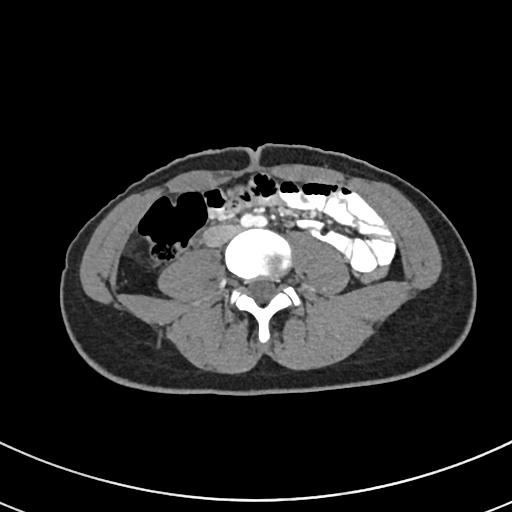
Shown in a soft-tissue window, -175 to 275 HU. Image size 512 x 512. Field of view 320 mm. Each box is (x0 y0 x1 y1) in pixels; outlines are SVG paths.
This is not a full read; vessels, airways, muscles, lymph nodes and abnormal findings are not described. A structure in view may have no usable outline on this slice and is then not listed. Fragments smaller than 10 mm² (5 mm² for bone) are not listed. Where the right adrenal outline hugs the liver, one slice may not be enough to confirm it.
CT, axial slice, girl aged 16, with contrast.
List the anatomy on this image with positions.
| Structure | Location |
|---|---|
| Liver | (135 252 143 265) |
| Large intestine | outline M188 191L199 192L202 195L207 209V222L190 241L187 251L169 263L156 265L149 257L150 246L138 232L137 224L157 198Z; (358 265 389 283); about 15.5 cm² on this slice |
| Small intestine | outline M262 171L274 180H290L299 186L304 182H326L352 189L378 214L393 235L395 249L391 262L367 272L355 270L339 249L296 225L295 220L298 219L318 220L341 235L351 238L364 236L318 210L260 205L209 218L202 194L204 190L216 186L222 189L239 186L245 184L252 174Z; about 30.5 cm² on this slice |
| Skeleton | (225 230 290 279); outline M288 287H291L293 289L299 300V303L296 305L292 302L289 305L277 310L270 317L268 321L269 337L266 341L262 342L259 338V324L255 316L247 310L240 309L236 305V303L231 300L232 294L234 291L239 292L240 295L245 294L250 297L258 307L265 308L276 295L279 293H284V289Z |
| Outer skin contour | outline M264 144H301L346 154L386 170L422 192L453 225L473 263L476 307L463 342L444 361L411 377L301 393H157L120 385L98 373L73 346L60 308V279L68 248L75 236L125 189L178 158L214 148Z |